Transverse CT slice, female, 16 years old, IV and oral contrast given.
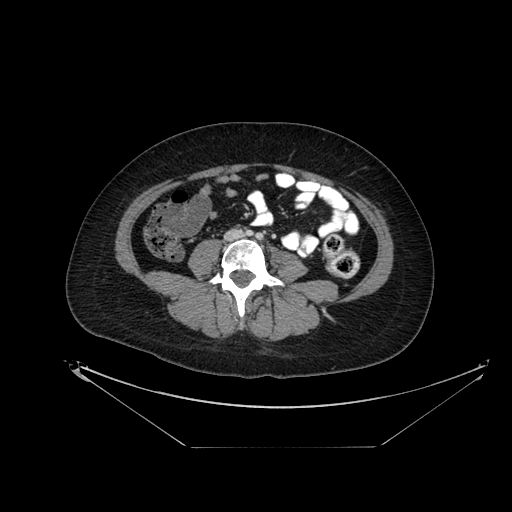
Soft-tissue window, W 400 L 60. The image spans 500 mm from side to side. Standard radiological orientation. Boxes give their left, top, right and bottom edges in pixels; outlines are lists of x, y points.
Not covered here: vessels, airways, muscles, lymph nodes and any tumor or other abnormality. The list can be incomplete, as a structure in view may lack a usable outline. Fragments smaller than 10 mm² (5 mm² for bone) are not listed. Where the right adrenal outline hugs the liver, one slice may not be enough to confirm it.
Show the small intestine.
Outline (206, 183) (209, 184) (211, 187) (208, 196) (211, 201) (211, 210) (213, 212) (216, 212) (216, 216) (213, 219) (208, 217) (198, 232) (193, 236) (188, 237) (188, 202) (191, 197) (196, 194) (200, 188); left=215, top=174, right=240, bottom=183; left=225, top=187, right=237, bottom=197; outline (254, 190) (259, 190) (263, 194) (266, 206) (273, 216) (273, 221) (270, 225) (250, 225) (250, 223) (256, 217) (257, 213) (254, 205) (246, 197); left=255, top=173, right=268, bottom=180; outline (278, 173) (291, 174) (298, 181) (305, 180) (322, 183) (338, 191) (347, 201) (347, 209) (353, 211) (357, 217) (359, 223) (357, 232) (354, 235) (349, 235) (342, 227) (340, 230) (330, 232) (321, 238) (318, 235) (317, 229) (320, 225) (331, 220) (333, 212) (332, 206) (316, 193) (305, 208) (295, 209) (295, 198) (302, 191) (294, 184) (287, 187) (277, 185) (274, 176); outline (294, 231) (298, 232) (302, 237) (310, 234) (319, 241) (313, 251) (304, 257) (299, 255) (297, 251) (285, 247) (280, 239) (282, 236).
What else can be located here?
- Large intestine: left=143, top=188, right=188, bottom=262; left=322, top=233, right=360, bottom=278
- Skeleton: outline (242, 239) (251, 240) (260, 247) (266, 271) (271, 276) (277, 278) (282, 284) (264, 284) (258, 290) (253, 289) (245, 299) (244, 313) (241, 316) (237, 310) (235, 296) (232, 292) (230, 290) (224, 290) (220, 282) (213, 283) (211, 280) (216, 275) (219, 275) (221, 278) (223, 276) (224, 269) (221, 264) (225, 249) (230, 244) with a hole (244, 270) (249, 270) (252, 273) (252, 278) (248, 284) (238, 287) (230, 276) (233, 273)
- Outer skin contour: outline (221, 122) (295, 122) (324, 128) (359, 144) (395, 175) (425, 226) (434, 270) (433, 293) (423, 324) (401, 352) (369, 367) (328, 375) (228, 377) (168, 363) (144, 351) (93, 335) (76, 321) (66, 300) (66, 271) (78, 230) (96, 197) (131, 160) (154, 144) (192, 128)